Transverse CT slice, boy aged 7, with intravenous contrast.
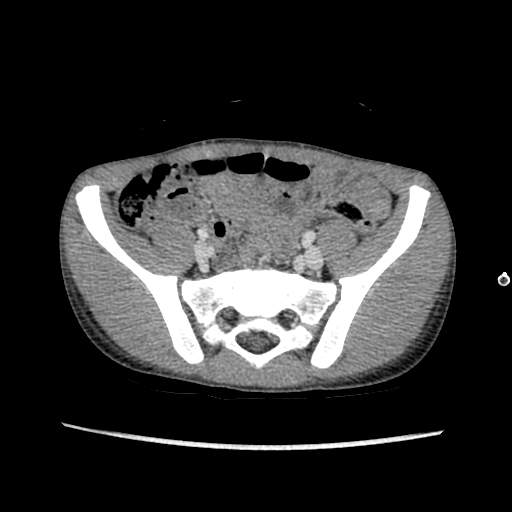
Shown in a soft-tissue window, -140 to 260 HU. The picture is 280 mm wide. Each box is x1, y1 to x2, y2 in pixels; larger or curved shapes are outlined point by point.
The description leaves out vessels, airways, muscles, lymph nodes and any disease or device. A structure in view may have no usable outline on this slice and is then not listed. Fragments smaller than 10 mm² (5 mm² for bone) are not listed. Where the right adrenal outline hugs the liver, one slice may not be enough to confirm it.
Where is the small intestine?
Outline [250, 151, 263, 151, 316, 168, 374, 178, 390, 195, 389, 214, 384, 219, 377, 219, 351, 197, 323, 197, 312, 208, 312, 222, 299, 237, 301, 247, 297, 251, 287, 254, 263, 251, 254, 259, 221, 272, 213, 267, 214, 248, 205, 222, 168, 223, 141, 235, 128, 230, 118, 218, 115, 194, 140, 172, 169, 161].
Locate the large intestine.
Outline [329, 198, 346, 199, 360, 205, 373, 218, 375, 225, 372, 230, 366, 234, 360, 235, 350, 224, 344, 220, 338, 217, 326, 215, 316, 209, 317, 204, 322, 200].
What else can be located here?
Bones: outline [90, 185, 99, 187, 99, 200, 106, 224, 113, 238, 126, 254, 153, 274, 177, 277, 178, 298, 203, 355, 201, 361, 189, 363, 176, 351, 158, 305, 145, 284, 102, 246, 86, 227, 77, 204, 76, 194]; outline [245, 269, 295, 273, 315, 282, 335, 285, 334, 300, 313, 325, 303, 322, 288, 307, 266, 319, 286, 331, 303, 326, 311, 338, 301, 351, 286, 350, 256, 367, 226, 347, 222, 339, 211, 343, 204, 337, 204, 332, 212, 324, 205, 326, 197, 320, 183, 298, 181, 285, 186, 280, 195, 281] with a hole [228, 305, 242, 315, 262, 317, 239, 324, 229, 333, 222, 333, 212, 322, 217, 311] with a hole [249, 328, 270, 331, 279, 337, 280, 342, 264, 354, 252, 354, 242, 349, 234, 338, 238, 332]; outline [413, 185, 430, 194, 415, 239, 370, 286, 352, 319, 342, 350, 335, 360, 326, 368, 313, 365, 312, 355, 328, 319, 341, 298, 339, 279, 366, 271, 392, 245, 403, 223, 409, 202, 409, 189]
Skin surface: outline [215, 138, 312, 144, 413, 168, 434, 182, 453, 224, 455, 275, 441, 329, 428, 352, 415, 366, 399, 377, 361, 388, 250, 393, 133, 371, 109, 358, 89, 339, 68, 300, 59, 257, 60, 215, 71, 185, 82, 172, 98, 164, 158, 154]